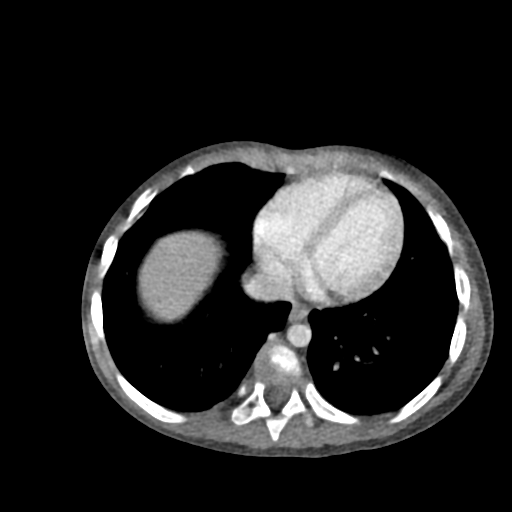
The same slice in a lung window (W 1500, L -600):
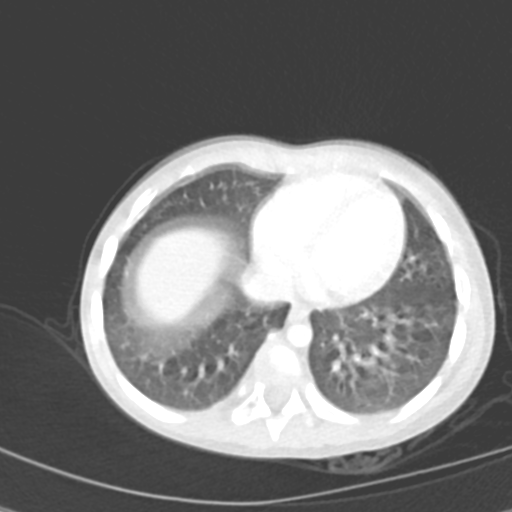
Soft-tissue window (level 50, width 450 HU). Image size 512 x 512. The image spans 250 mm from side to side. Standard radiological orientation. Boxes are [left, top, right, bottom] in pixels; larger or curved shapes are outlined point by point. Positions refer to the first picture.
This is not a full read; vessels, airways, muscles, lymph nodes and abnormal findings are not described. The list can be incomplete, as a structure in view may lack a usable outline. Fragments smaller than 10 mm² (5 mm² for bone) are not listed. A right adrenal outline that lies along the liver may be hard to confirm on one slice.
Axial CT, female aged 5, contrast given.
Outlined structures:
- Right lung: outline 219,164 238,164 260,174 282,176 280,183 259,204 251,218 247,259 236,253 230,237 218,229 200,225 169,229 153,237 136,263 130,262 125,269 131,291 128,312 140,326 152,330 188,330 195,324 206,323 222,307 226,297 220,284 222,278 232,280 252,304 273,306 286,302 290,307 283,326 267,333 243,376 227,396 204,409 176,409 145,395 116,364 104,330 104,280 120,241 154,199 185,178
- Liver: outline 185,231 200,232 214,238 221,247 219,261 210,282 190,309 176,320 163,321 145,307 140,294 139,275 149,252 160,240
- Heart: outline 328,173 365,176 386,187 399,205 403,236 390,273 376,289 349,303 312,306 281,291 262,271 255,255 253,231 258,214 277,191 296,180
- Spinal canal: [266, 386, 289, 407]
- Esophagus: [289, 303, 307, 321]
- Left lung: outline 396,190 407,193 419,205 445,247 453,275 457,312 447,356 434,377 418,393 393,409 352,413 329,401 316,386 308,364 308,348 312,341 309,317 314,310 321,312 357,304 389,280 402,257 406,238 404,212 with a hole 371,345 387,356 374,356 369,349 with a hole 355,353 366,360 372,357 374,364 358,364 351,358
- Skeleton: [91, 292, 103, 337]; [101, 236, 117, 275]; outline 119,375 143,396 165,410 182,417 183,419 178,422 168,422 154,417 127,395 118,381 117,377; outline 147,190 153,193 154,192 154,195 128,221 136,201; outline 257,383 263,385 263,400 270,412 266,416 257,416 245,423 238,424 232,418 233,412 250,397 254,392 255,385; outline 294,390 297,392 304,407 304,410 292,414 287,419 279,431 277,439 275,440 272,438 270,430 267,425 267,421 280,420 285,417 282,410 289,401; [272, 347, 298, 371]; outline 310,383 323,400 334,408 356,420 352,423 342,423 319,416 313,409 306,396 306,388; outline 437,378 440,379 440,383 432,396 424,404 403,419 398,421 392,421 399,415 403,408 410,401; outline 429,211 431,211 434,215 439,215 445,222 452,241 451,252 445,235 440,228 434,223; [450, 318, 465, 361]; [455, 267, 470, 308]
- Outer skin contour: outline 232,139 261,140 285,146 328,143 373,146 410,162 431,177 450,197 465,220 485,266 492,299 493,333 487,360 477,381 449,414 427,429 383,447 323,457 263,457 208,449 164,435 136,419 109,394 93,369 82,327 84,281 95,245 119,206 155,172 195,148